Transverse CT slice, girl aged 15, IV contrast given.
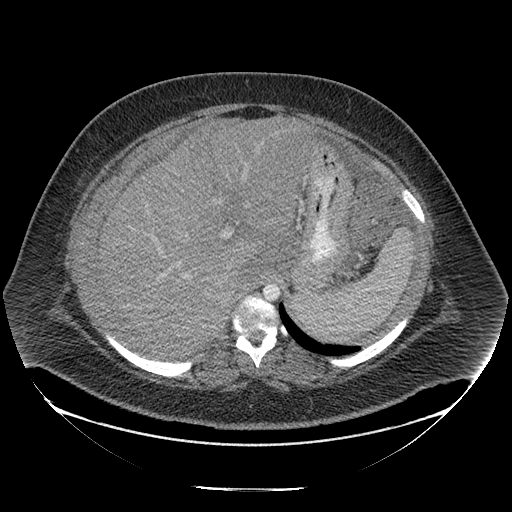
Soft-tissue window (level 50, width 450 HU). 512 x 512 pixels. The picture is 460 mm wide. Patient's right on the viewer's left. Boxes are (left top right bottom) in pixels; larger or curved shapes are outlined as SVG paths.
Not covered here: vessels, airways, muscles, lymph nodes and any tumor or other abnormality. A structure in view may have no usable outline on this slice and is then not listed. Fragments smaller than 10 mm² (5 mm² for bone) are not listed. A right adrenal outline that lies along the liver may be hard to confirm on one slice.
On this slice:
The liver is at outline M270 118H290L311 126L301 146L300 189L288 229L289 253L285 276L255 283L231 305L215 339L196 353L174 360L153 359L141 349L105 288L98 258L103 225L127 186L205 122L213 119Z. Spinal canal: (247 329 265 342). Left lung: outline M281 309L287 314V316L296 326L309 338L315 340L323 346L329 344L331 346H345L351 349L346 353L332 355L329 353H319L317 351H311L303 347L289 333L287 327L283 323L281 318Z. The spleen is at outline M404 224L410 228L414 238L411 268L396 305L381 322L351 339L323 340L309 334L293 319L287 309L289 299L310 292H337L362 281L375 269L391 237Z. Stomach: outline M312 134L320 137L337 153L350 174L353 189L345 219L348 251L332 271L327 287L292 293L290 272L304 234L309 209L303 146Z. Bones at outline M107 337L112 338L124 348L136 354L139 357L159 362H189L190 367L186 371L175 376H167L148 371L136 365L121 354Z; (234 316 245 332); outline M259 322L267 326H274L276 328V341L273 347L269 349L261 358L259 365L257 367L250 355L236 346V342L240 335H246L244 336L250 344L253 347L258 348L262 344V340L266 335L265 331L257 326Z; (244 297 274 317); (281 327 286 334); outline M404 320L406 322L400 333L391 343L375 355L351 366H339L332 362L333 360H342L356 355L365 348L380 340L390 332L399 322Z; outline M405 190L411 194L420 206L424 216L423 221H421L415 215L405 201L403 196V192Z. The skin surface is at outline M211 72H283L335 80L380 101L417 134L457 192L507 293L504 317L494 349L473 382L433 387L385 409L347 421L302 429L231 431L192 427L138 415L97 399L46 371L26 365L11 330L3 289L35 208L62 157L82 129L123 96L163 80Z.